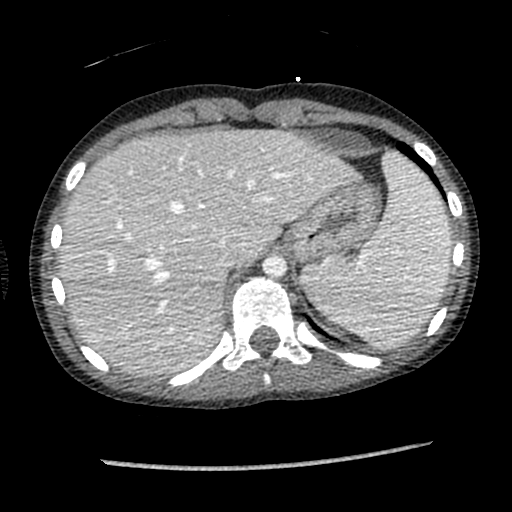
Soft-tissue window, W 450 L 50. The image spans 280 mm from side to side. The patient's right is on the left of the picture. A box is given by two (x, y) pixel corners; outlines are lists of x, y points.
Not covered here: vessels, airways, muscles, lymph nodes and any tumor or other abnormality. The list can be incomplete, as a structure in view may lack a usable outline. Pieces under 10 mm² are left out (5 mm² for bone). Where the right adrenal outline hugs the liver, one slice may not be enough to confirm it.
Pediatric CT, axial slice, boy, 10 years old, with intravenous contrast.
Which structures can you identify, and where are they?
| Structure | Location |
|---|---|
| Spinal canal | (250, 327)-(278, 353) |
| Left lung | outline (400, 143) (403, 143) (409, 147) (421, 159) (425, 167) (421, 166) (403, 152) (398, 147) |
| Liver | outline (234, 129) (286, 131) (352, 167) (361, 178) (315, 199) (286, 225) (277, 240) (255, 262) (230, 276) (223, 300) (221, 336) (207, 357) (166, 378) (144, 379) (129, 375) (110, 364) (82, 339) (69, 308) (60, 265) (60, 237) (72, 192) (97, 159) (133, 138) (148, 134) |
| Spleen | outline (389, 147) (415, 164) (442, 198) (450, 225) (452, 255) (446, 289) (424, 330) (403, 347) (381, 351) (323, 316) (303, 295) (299, 269) (311, 262) (349, 260) (358, 253) (382, 217) (386, 205) (388, 190) (381, 155) |
| Stomach | outline (365, 182) (379, 193) (381, 209) (373, 227) (352, 251) (343, 256) (320, 257) (303, 262) (294, 262) (285, 255) (282, 250) (284, 235) (316, 203) (343, 188) |
| Bones | (51, 224)-(61, 248); (51, 278)-(65, 303); (66, 162)-(84, 189); (81, 346)-(107, 370); outline (254, 278) (279, 284) (284, 290) (291, 310) (293, 332) (295, 334) (300, 323) (304, 323) (316, 341) (298, 343) (310, 354) (310, 359) (305, 363) (294, 363) (286, 357) (278, 358) (273, 355) (280, 337) (274, 328) (262, 324) (251, 333) (248, 340) (249, 346) (258, 354) (256, 358) (245, 360) (236, 369) (230, 370) (223, 365) (226, 357) (224, 355) (191, 381) (173, 384) (171, 382) (177, 375) (209, 357) (225, 332) (234, 336) (234, 296) (242, 285); (341, 353)-(379, 369); (415, 143)-(435, 164); (428, 308)-(446, 334); (448, 191)-(462, 216); (453, 243)-(464, 265) |
| Skin surface | (1, 249)-(6, 277); outline (292, 81) (343, 85) (380, 98) (421, 126) (463, 178) (477, 217) (479, 266) (471, 303) (456, 336) (436, 356) (409, 373) (325, 399) (268, 401) (213, 410) (151, 407) (112, 399) (77, 381) (58, 362) (44, 337) (32, 302) (28, 277) (36, 216) (46, 190) (67, 154) (111, 111) (152, 92) (193, 84) (260, 87) |